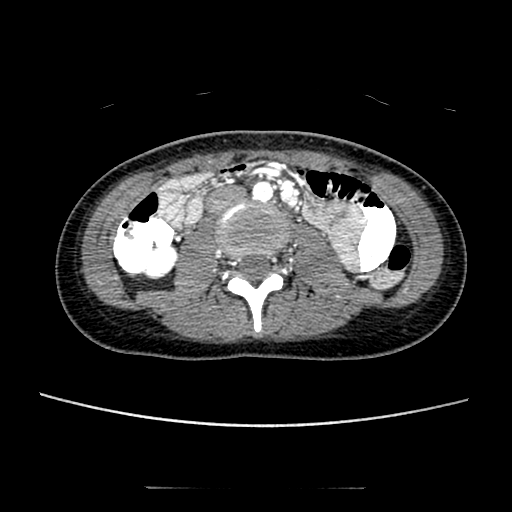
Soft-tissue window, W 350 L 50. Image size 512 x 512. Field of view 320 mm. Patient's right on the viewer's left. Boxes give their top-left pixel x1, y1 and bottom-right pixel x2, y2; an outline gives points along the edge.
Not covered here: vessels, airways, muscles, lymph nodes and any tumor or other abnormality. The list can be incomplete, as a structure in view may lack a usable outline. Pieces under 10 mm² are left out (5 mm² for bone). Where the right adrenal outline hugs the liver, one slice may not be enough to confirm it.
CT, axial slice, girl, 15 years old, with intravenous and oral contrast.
Anatomy:
- Small intestine: outline [242, 161, 258, 163, 243, 175, 213, 175, 199, 185, 198, 189, 204, 202, 203, 212, 198, 223, 189, 231, 179, 231, 171, 222, 159, 215, 161, 206, 161, 196, 157, 188, 159, 183, 180, 174, 214, 170, 227, 164]; outline [290, 166, 348, 174, 366, 183, 378, 194, 389, 208, 395, 227, 391, 248, 379, 264, 363, 272, 350, 271, 343, 265, 327, 233, 302, 215, 309, 186]
- Large intestine: outline [151, 189, 155, 190, 159, 197, 156, 215, 171, 226, 174, 234, 168, 244, 157, 244, 151, 247, 145, 256, 141, 270, 138, 273, 132, 273, 123, 269, 115, 260, 112, 254, 112, 240, 123, 216]; outline [401, 240, 409, 243, 412, 248, 411, 261, 405, 277, 398, 285, 394, 287, 386, 289, 373, 288, 367, 282, 368, 274, 377, 269, 390, 256, 396, 243]
- Right kidney: x1=145 y1=245 x2=176 y2=278
- Bones: x1=224 y1=207 x2=238 y2=219; outline [273, 274, 277, 274, 280, 276, 282, 279, 282, 284, 278, 289, 270, 291, 265, 296, 261, 306, 261, 328, 257, 331, 254, 328, 253, 315, 247, 300, 243, 296, 231, 291, 228, 288, 228, 283, 233, 278, 241, 278, 252, 287, 257, 288, 264, 280]
- Skin surface: outline [224, 130, 296, 130, 326, 134, 385, 154, 424, 178, 453, 212, 465, 243, 465, 281, 449, 316, 430, 335, 406, 349, 380, 357, 338, 361, 272, 357, 185, 361, 118, 353, 89, 339, 64, 310, 55, 279, 58, 242, 74, 206, 98, 179, 125, 160, 174, 140]